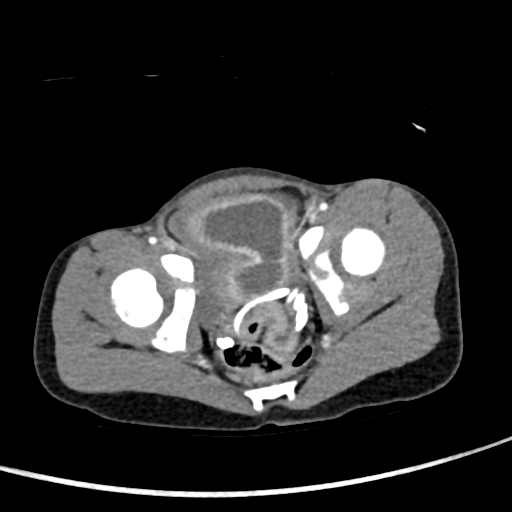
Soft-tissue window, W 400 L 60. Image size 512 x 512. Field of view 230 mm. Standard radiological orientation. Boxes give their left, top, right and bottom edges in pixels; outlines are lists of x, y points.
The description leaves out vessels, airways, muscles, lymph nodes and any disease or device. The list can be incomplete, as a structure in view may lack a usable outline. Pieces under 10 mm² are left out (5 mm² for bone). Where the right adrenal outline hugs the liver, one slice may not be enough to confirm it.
CT, axial slice, 5-year-old girl, with contrast.
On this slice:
The small intestine is at outline (252, 195) (275, 200) (284, 207) (286, 271) (282, 282) (270, 291) (250, 301) (235, 303) (225, 300) (219, 291) (218, 285) (227, 267) (226, 254) (197, 240) (191, 234) (187, 221) (194, 211) (207, 204); 15.3 cm². The large intestine is at outline (268, 302) (278, 302) (285, 308) (289, 321) (299, 335) (297, 346) (288, 354) (280, 353) (260, 340) (228, 336) (223, 332) (225, 319) (229, 315) (242, 314) (260, 304); 5.1 cm². Urinary bladder: outline (196, 203) (198, 204) (185, 219) (185, 230) (200, 244) (220, 253) (225, 261) (224, 268) (216, 284) (217, 294) (223, 304) (223, 313) (219, 320) (209, 327) (204, 326) (198, 316) (201, 293) (200, 260) (172, 232) (169, 226) (169, 218) (174, 212); outline (266, 193) (275, 193) (290, 196) (297, 201) (297, 212) (294, 223) (294, 244) (299, 261) (300, 274) (298, 281) (294, 284) (289, 283) (287, 280) (288, 211) (286, 206) (281, 201) (265, 195); 6.8 cm². The rectum is at outline (239, 340) (256, 342) (284, 357) (291, 355) (302, 344) (311, 343) (314, 347) (314, 353) (299, 370) (287, 377) (266, 382) (254, 382) (228, 368) (220, 356) (222, 347); 5.3 cm². The right femoral head is at left=112, top=270, right=161, bottom=325; 4.4 cm². Left femoral head at left=341, top=228, right=384, bottom=275; 3.3 cm². The other bones are at outline (179, 288) (193, 289) (194, 303) (185, 334) (185, 348) (183, 350) (169, 352) (156, 347) (152, 343) (152, 340) (156, 337) (156, 333) (165, 319) (171, 314) (174, 307) (175, 292); left=161, top=254, right=193, bottom=282; outline (292, 381) (295, 382) (293, 387) (293, 399) (289, 399) (288, 396) (284, 393) (274, 398) (264, 398) (261, 400) (262, 407) (259, 410) (254, 408) (252, 400) (245, 394) (245, 392) (249, 390); left=299, top=226, right=323, bottom=258; outline (326, 251) (327, 257) (331, 264) (331, 268) (343, 283) (341, 293) (338, 296) (339, 300) (341, 302) (345, 302) (348, 305) (347, 311) (339, 315) (335, 313) (310, 274) (311, 271) (318, 279) (325, 279) (327, 277) (328, 272) (318, 267) (315, 263) (316, 257) (319, 254). The skin surface is at outline (236, 167) (266, 168) (328, 183) (386, 179) (416, 190) (433, 204) (448, 226) (455, 245) (461, 306) (461, 358) (444, 385) (417, 399) (363, 409) (326, 421) (246, 431) (174, 429) (111, 421) (69, 405) (45, 388) (36, 371) (33, 342) (42, 288) (57, 256) (70, 244) (89, 234) (143, 220) (180, 189) (206, 174).